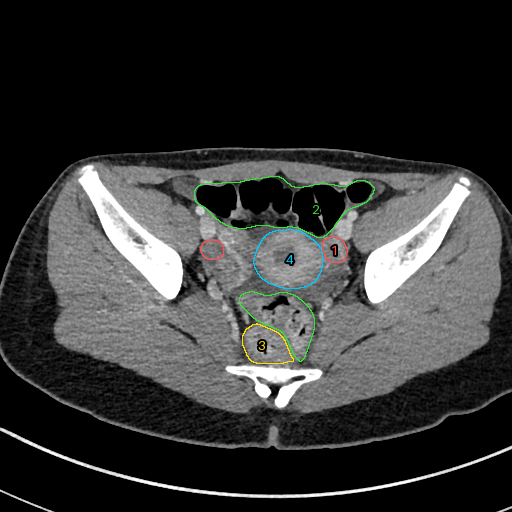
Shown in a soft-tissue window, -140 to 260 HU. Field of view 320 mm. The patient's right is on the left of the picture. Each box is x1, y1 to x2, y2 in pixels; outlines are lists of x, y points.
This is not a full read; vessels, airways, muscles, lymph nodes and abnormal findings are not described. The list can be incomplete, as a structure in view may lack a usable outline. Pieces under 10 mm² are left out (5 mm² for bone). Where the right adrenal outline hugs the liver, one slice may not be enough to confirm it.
Axial CT, 12-year-old girl, with contrast.
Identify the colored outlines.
1: gonads
2: large bowel
3: rectum
4: uterus with cervix
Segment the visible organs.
[{"structure": "large bowel", "location": ["outline [268, 176, 279, 176, 295, 187, 319, 183, 345, 186, 356, 180, 365, 180, 374, 190, 366, 202, 347, 210, 323, 237, 291, 226, 231, 227, 216, 219, 194, 199, 194, 190, 200, 184, 239, 182]", "outline [249, 291, 264, 295, 287, 292, 297, 296, 309, 307, 314, 317, 314, 329, 305, 356, 301, 361, 294, 356, 286, 338, 279, 330, 256, 320, 240, 305, 240, 295]"]},
{"structure": "gonads", "location": ["x1=200 y1=239 x2=223 y2=259", "x1=322 y1=237 x2=347 y2=262"]},
{"structure": "rectum", "location": ["x1=242 y1=323 x2=293 y2=363"]},
{"structure": "uterus with cervix", "location": ["outline [286, 229, 305, 233, 321, 248, 321, 271, 316, 280, 307, 286, 283, 288, 273, 285, 262, 279, 254, 267, 254, 255, 262, 238, 269, 232]"]},
{"structure": "bone", "location": ["outline [90, 165, 104, 187, 124, 210, 180, 257, 182, 280, 174, 297, 164, 297, 107, 236, 96, 209, 78, 180, 83, 175, 82, 169]", "outline [228, 366, 272, 367, 287, 368, 290, 370, 317, 369, 321, 372, 321, 374, 316, 379, 302, 383, 292, 394, 287, 403, 282, 407, 278, 407, 275, 404, 275, 400, 280, 389, 285, 385, 302, 381, 305, 378, 304, 375, 294, 375, 285, 381, 272, 381, 257, 375, 256, 379, 270, 390, 270, 393, 266, 397, 262, 397, 255, 390, 255, 382, 253, 379, 247, 375, 239, 375, 228, 371, 226, 369]", "outline [456, 183, 465, 187, 469, 193, 458, 208, 436, 250, 385, 299, 372, 302, 364, 286, 364, 271, 369, 255, 415, 227, 447, 196]", "x1=460 y1=177 x2=469 y2=185"]},
{"structure": "body surface (skin)", "location": ["outline [223, 147, 352, 150, 452, 164, 484, 180, 511, 212, 510, 395, 477, 411, 452, 417, 423, 433, 360, 447, 302, 452, 263, 447, 216, 450, 152, 439, 96, 419, 42, 393, 1, 362, 1, 270, 29, 215, 69, 166, 102, 154]"]}]